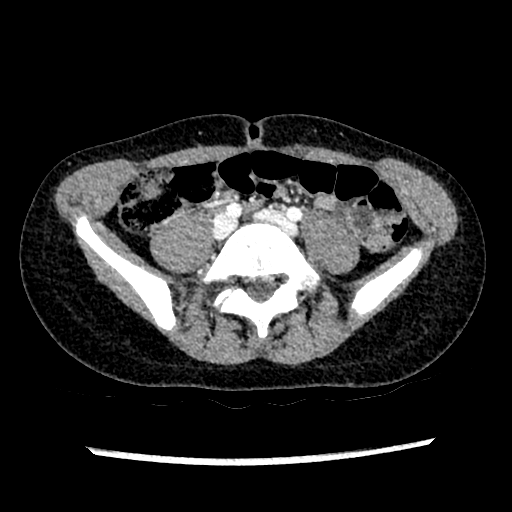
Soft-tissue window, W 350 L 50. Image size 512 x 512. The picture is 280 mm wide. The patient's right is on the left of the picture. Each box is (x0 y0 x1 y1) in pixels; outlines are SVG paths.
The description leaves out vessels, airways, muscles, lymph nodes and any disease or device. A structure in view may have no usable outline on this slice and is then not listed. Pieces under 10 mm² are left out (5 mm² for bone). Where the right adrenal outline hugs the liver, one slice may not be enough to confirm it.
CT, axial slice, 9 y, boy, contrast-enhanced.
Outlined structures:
Large intestine at outline M207 161L216 163L218 177L217 193L211 200L184 209L148 235L137 236L123 230L117 219L118 192L135 173L152 167Z; (362 210 410 251). Small intestine at outline M255 149L276 150L324 162L368 166L395 190L403 207L380 220L361 237L329 211L312 204L301 188L294 184H288L279 197L247 213L242 209V199L238 195L226 194L220 181L218 163L232 154Z. Skeleton: outline M81 217L88 221L94 233L111 250L165 282L169 290L171 309L175 319L172 327L169 329L161 327L131 284L80 237L76 230V225Z; outline M251 224H269L282 230L317 275L313 287L296 291L297 303L293 308L271 318L263 337L248 317L223 311L219 305L213 304V298L225 290L240 289L255 302L262 303L289 277L282 272L255 276L231 274L209 281L205 278L232 234Z; outline M415 249L418 250L421 255L419 261L412 271L375 307L365 313H359L352 305L358 291L368 282L393 267Z. Outer skin contour: outline M209 114H229L251 121L280 114L327 118L416 152L442 167L460 184L481 227L485 272L481 292L469 320L433 363L402 381L369 388L219 391L149 387L98 373L68 354L51 337L30 304L20 271L22 227L34 195L46 175L64 158L85 148L181 119Z.